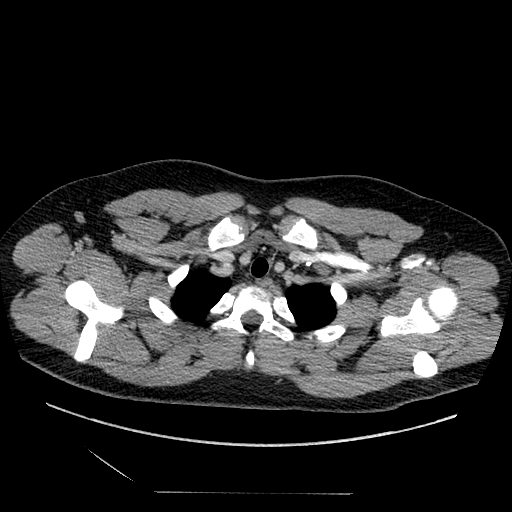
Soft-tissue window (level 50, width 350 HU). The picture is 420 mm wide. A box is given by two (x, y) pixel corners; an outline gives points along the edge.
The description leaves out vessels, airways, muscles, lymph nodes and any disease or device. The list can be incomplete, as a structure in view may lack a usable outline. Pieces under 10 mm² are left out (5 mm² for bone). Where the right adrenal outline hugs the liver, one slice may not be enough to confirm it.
Axial CT, boy aged 15, with intravenous and oral contrast.
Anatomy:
[{"structure": "spinal canal", "location": ["(240, 310)-(262, 328)"]},
{"structure": "right lung", "location": ["(172, 271)-(229, 321)"]},
{"structure": "left lung", "location": ["(286, 284)-(335, 327)"]},
{"structure": "esophagus", "location": ["(253, 277)-(271, 287)"]},
{"structure": "bones", "location": ["outline (78, 281) (88, 283) (102, 303) (113, 308) (121, 309) (121, 316) (112, 323) (98, 321) (95, 324) (96, 340) (90, 355) (83, 360) (78, 360) (74, 355) (82, 330) (88, 321) (88, 317) (81, 310) (70, 305) (65, 297) (66, 289) (71, 284)", "outline (150, 298) (155, 298) (163, 303) (174, 314) (175, 317) (170, 322) (165, 322) (159, 318) (150, 307)", "outline (184, 265) (188, 267) (187, 273) (174, 286) (171, 286) (168, 281) (168, 277) (177, 269)", "(208, 218)-(243, 250)", "outline (245, 288) (252, 288) (253, 294) (258, 295) (263, 302) (267, 301) (269, 303) (273, 319) (291, 333) (291, 339) (285, 340) (279, 336) (272, 338) (263, 330) (260, 330) (260, 325) (264, 317) (253, 308) (247, 310) (240, 316) (240, 321) (245, 332) (239, 332) (231, 327) (221, 332) (212, 328) (214, 323) (223, 318) (227, 318) (233, 310) (233, 307) (231, 306) (218, 313) (211, 311) (213, 307) (225, 294) (236, 297)", "(246, 352)-(253, 364)", "(257, 289)-(260, 292)", "outline (276, 298) (285, 299) (287, 308) (293, 317) (293, 321) (286, 319) (276, 311) (273, 305) (274, 300)", "outline (301, 219) (304, 220) (315, 232) (317, 243) (314, 248) (290, 242) (283, 238) (290, 231) (296, 222)", "(315, 325)-(344, 342)", "(330, 282)-(346, 304)", "outline (418, 298) (421, 299) (422, 307) (439, 325) (439, 328) (433, 332) (427, 333) (396, 333) (384, 336) (381, 331) (383, 319) (386, 316) (406, 316) (410, 312) (413, 303)", "(413, 351)-(437, 376)", "(429, 287)-(456, 318)"]},
{"structure": "skin surface", "location": ["outline (165, 159) (194, 160) (264, 179) (334, 174) (368, 176) (446, 204) (488, 226) (510, 252) (510, 290) (497, 339) (479, 378) (468, 387) (412, 401) (388, 411) (326, 413) (117, 399) (78, 389) (29, 365) (14, 338) (2, 295) (1, 235) (34, 203) (60, 186) (135, 164)"]}]